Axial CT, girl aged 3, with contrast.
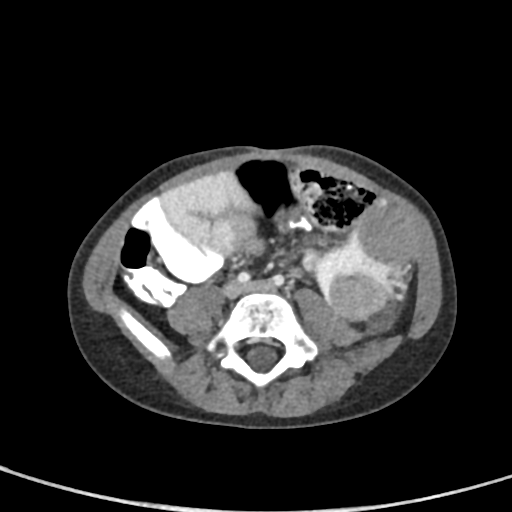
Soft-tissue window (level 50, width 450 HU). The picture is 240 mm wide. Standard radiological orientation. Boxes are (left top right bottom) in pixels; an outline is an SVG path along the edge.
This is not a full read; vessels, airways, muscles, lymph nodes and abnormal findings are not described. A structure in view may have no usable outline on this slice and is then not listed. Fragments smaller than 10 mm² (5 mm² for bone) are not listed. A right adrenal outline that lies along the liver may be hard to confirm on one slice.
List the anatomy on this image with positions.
| Organ or tissue | Where |
|---|---|
| Large intestine | outline M130 226L149 233L156 263L167 276L187 285L186 291L178 298L173 307L161 308L150 305L134 295L124 283L119 270V252L125 232Z; outline M253 158H272L317 168L372 190L378 199L340 244L311 247L300 239L279 234L240 185L234 170Z; about 24.8 cm² on this slice |
| Small intestine | outline M230 168L239 187L261 212L256 225L265 250L257 256L244 251L230 253L225 257V265L202 283L184 281L167 268L152 242L150 231L132 225L130 220L151 198Z; about 20.7 cm² on this slice |
| Left kidney | outline M384 204L400 206L412 217L418 239L412 257L388 275L396 301V317L392 326L380 333L363 321L339 316L327 303L313 269L320 258L347 239L369 211Z; about 18.1 cm² on this slice |
| Skeleton | outline M123 311L127 312L157 338L166 347L169 354L163 357H159L148 349L125 324L121 316Z; outline M251 294H274L282 298L291 308L301 330L317 349L315 355L300 367H288L263 385H257L233 368L224 367L219 359L211 355L209 348L238 302Z with a hole M268 336L279 339L285 345L286 353L268 373L258 374L234 352L232 346L245 337Z |
| Outer skin contour | outline M314 144L350 150L384 166L419 192L441 223L453 263L457 311L449 342L427 376L406 395L372 413L336 423L293 429H246L186 421L145 409L109 387L80 352L68 315L70 268L80 245L100 217L143 176L180 156L228 146L282 150Z |